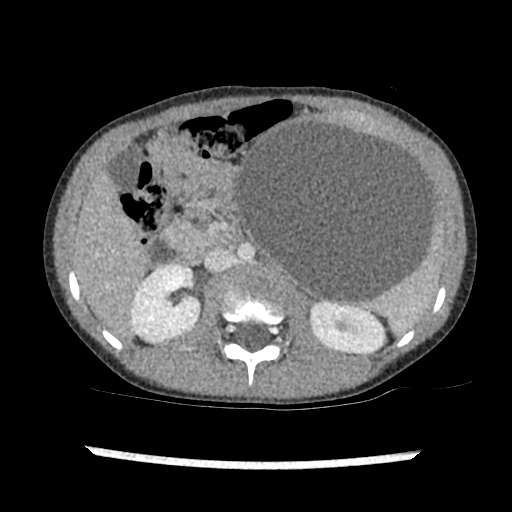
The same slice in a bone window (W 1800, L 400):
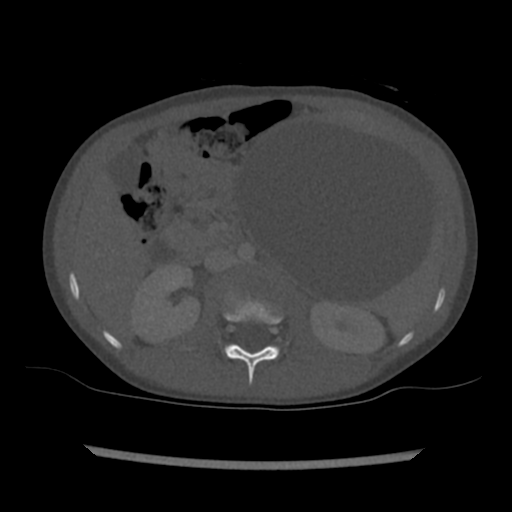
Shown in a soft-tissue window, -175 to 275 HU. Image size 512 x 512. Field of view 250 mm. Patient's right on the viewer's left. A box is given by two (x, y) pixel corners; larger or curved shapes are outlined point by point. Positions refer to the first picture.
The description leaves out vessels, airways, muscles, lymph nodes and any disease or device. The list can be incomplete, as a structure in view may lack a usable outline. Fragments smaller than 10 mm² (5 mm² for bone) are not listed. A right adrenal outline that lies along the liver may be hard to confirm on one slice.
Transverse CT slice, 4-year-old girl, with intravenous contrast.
Anatomy:
Liver: outline (104, 165) (119, 207) (139, 242) (146, 270) (131, 295) (129, 324) (133, 339) (129, 343) (118, 339) (92, 312) (73, 264) (80, 210) (94, 177). Gallbladder at (109, 143)-(139, 185). Large intestine at outline (139, 144) (143, 144) (147, 148) (157, 175) (168, 185) (172, 195) (180, 202) (184, 210) (184, 215) (180, 219) (164, 226) (151, 238) (145, 250) (142, 248) (133, 225) (122, 210) (113, 184) (127, 188) (134, 182) (141, 162); outline (277, 97) (294, 100) (297, 104) (296, 114) (261, 134) (240, 157) (202, 158) (178, 143) (174, 137) (174, 128) (186, 118). The right kidney is at outline (165, 265) (177, 265) (192, 270) (195, 283) (182, 287) (171, 299) (177, 304) (186, 295) (194, 295) (200, 301) (200, 313) (195, 325) (187, 332) (168, 341) (148, 342) (138, 336) (132, 327) (133, 299) (140, 283) (153, 270). Duodenum at outline (158, 234) (161, 236) (164, 242) (172, 249) (182, 253) (189, 254) (189, 260) (183, 264) (161, 263) (152, 268) (148, 267) (145, 259) (146, 251) (151, 241). Small intestine: outline (171, 125) (175, 143) (187, 152) (205, 161) (223, 160) (239, 164) (232, 198) (236, 214) (234, 219) (220, 219) (204, 211) (189, 209) (158, 173) (147, 141) (155, 131). Pancreas: (163, 221)-(207, 252). Spinal canal at (235, 322)-(269, 351). Spleen: outline (330, 110) (362, 112) (403, 133) (429, 160) (441, 186) (445, 239) (437, 290) (427, 313) (399, 338) (393, 335) (387, 318) (381, 313) (307, 293) (254, 243) (236, 210) (238, 175) (255, 143) (284, 122). Left kidney at outline (319, 300) (354, 306) (374, 315) (385, 329) (387, 340) (383, 347) (368, 354) (351, 354) (321, 343) (314, 336) (309, 325) (310, 309). Skeleton: (69, 272)-(79, 299); (103, 330)-(121, 349); outline (229, 344) (237, 344) (250, 353) (261, 350) (268, 345) (273, 345) (279, 348) (279, 353) (275, 359) (262, 360) (255, 365) (252, 382) (250, 384) (248, 382) (248, 370) (246, 363) (243, 360) (229, 358) (225, 354) (223, 350) (225, 346); outline (248, 297) (251, 301) (256, 300) (260, 303) (268, 305) (269, 309) (271, 310) (270, 313) (273, 316) (281, 316) (281, 320) (277, 323) (267, 323) (262, 320) (257, 320) (255, 318) (250, 317) (245, 320) (230, 321) (224, 316) (226, 312) (234, 312) (236, 300) (246, 301); (397, 331)-(413, 346); (434, 288)-(445, 311). The outer skin contour is at outline (219, 86) (268, 89) (316, 86) (365, 94) (414, 116) (443, 141) (456, 159) (469, 190) (476, 226) (476, 264) (469, 296) (458, 319) (441, 341) (381, 385) (344, 399) (293, 405) (221, 403) (158, 395) (135, 387) (112, 371) (79, 338) (56, 305) (44, 267) (44, 227) (56, 185) (73, 155) (92, 134) (120, 116) (172, 96).